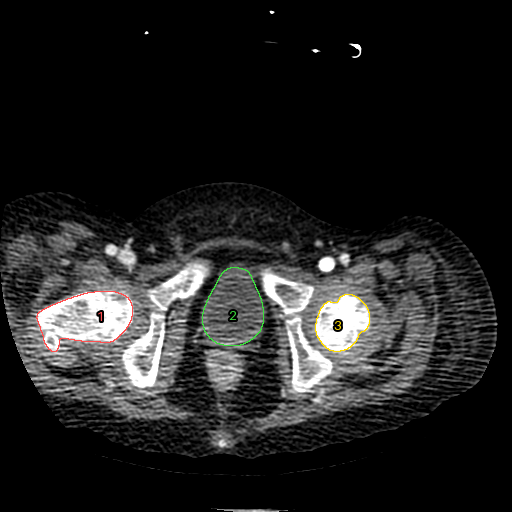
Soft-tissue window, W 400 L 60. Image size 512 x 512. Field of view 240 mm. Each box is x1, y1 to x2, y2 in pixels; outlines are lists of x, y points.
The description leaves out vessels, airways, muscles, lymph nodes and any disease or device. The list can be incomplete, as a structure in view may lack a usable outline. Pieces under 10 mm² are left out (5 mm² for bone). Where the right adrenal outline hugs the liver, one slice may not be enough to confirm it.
Pediatric CT, axial slice, male, 4 years old, with intravenous contrast.
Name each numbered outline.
1: upper right femur
2: bladder
3: head of the left femur
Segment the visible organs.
Upper right femur: outline [94, 291, 115, 291, 128, 297, 132, 305, 132, 316, 126, 329, 110, 342, 61, 338, 56, 351, 48, 349, 36, 318, 37, 313, 67, 298]
Bladder: outline [230, 267, 242, 268, 249, 272, 263, 307, 263, 323, 260, 331, 252, 339, 240, 345, 216, 343, 206, 334, 202, 324, 202, 313, 208, 296, 221, 273]
Rectum: outline [213, 347, 224, 347, 235, 350, 241, 355, 243, 359, 243, 371, 241, 377, 238, 383, 230, 390, 219, 391, 215, 389, 206, 373, 204, 357, 207, 350]
Head of the left femur: outline [344, 294, 352, 294, 366, 305, 369, 312, 369, 324, 358, 335, 356, 341, 350, 347, 340, 351, 333, 351, 326, 348, 317, 337, 315, 323, 323, 304, 327, 301, 336, 302]
Remaining bones: outline [152, 314, 160, 314, 163, 316, 163, 339, 161, 351, 153, 384, 139, 387, 132, 383, 129, 377, 130, 375, 124, 366, 122, 355, 134, 341, 138, 340, 148, 332]; outline [194, 265, 202, 266, 205, 269, 205, 274, 198, 287, 193, 293, 186, 297, 176, 297, 172, 299, 165, 309, 159, 310, 151, 299, 150, 292, 156, 287, 176, 276, 188, 266]; outline [266, 273, 272, 274, 290, 282, 310, 286, 313, 289, 311, 296, 305, 306, 298, 311, 286, 313, 284, 311, 284, 308, 267, 294, 264, 287, 264, 276]; outline [296, 316, 300, 319, 301, 331, 308, 345, 331, 362, 330, 372, 321, 377, 316, 383, 304, 391, 295, 391, 292, 384, 293, 357, 287, 323]
Body surface (skin): outline [216, 182, 240, 182, 267, 188, 319, 218, 342, 226, 372, 228, 396, 218, 417, 215, 435, 220, 451, 230, 480, 265, 495, 305, 495, 341, 477, 380, 426, 415, 389, 431, 310, 451, 256, 458, 151, 453, 120, 445, 64, 422, 33, 381, 1, 303, 1, 213, 12, 202, 28, 194, 57, 191, 133, 214, 180, 190]